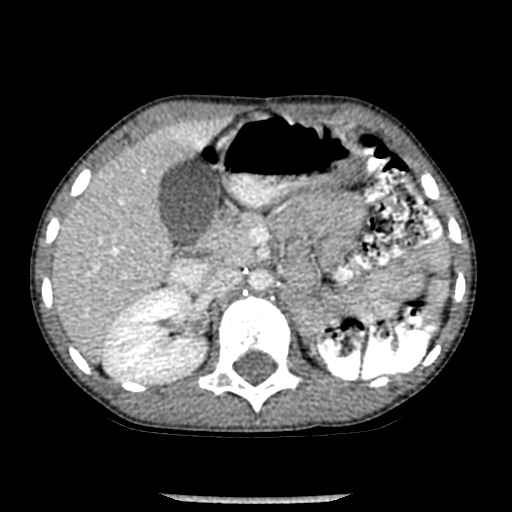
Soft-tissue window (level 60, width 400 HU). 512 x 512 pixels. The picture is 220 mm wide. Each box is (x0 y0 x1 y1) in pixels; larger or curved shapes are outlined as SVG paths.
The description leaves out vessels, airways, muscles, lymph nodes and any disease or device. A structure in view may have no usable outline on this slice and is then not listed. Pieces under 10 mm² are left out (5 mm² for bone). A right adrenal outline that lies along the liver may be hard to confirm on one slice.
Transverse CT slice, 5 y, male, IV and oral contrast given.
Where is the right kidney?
Outline M163 287L186 292L197 308L207 342L202 360L191 372L168 383H140L110 375L102 363L104 340L110 324L126 306Z; 14.5 cm².
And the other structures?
Liver: outline M213 115L232 117L194 153L172 163L159 174L157 213L172 245L161 281L115 313L105 330L99 359L92 364L69 336L55 304L52 270L62 224L98 172L129 145L166 124Z; 34.5 cm²
Gallbladder: outline M189 160L200 162L216 176L220 193L206 230L191 241L179 242L173 239L164 227L159 206V186L162 176L168 169Z; 7.3 cm²
Duodenum: outline M227 200L232 202L237 208L236 219L228 230L217 234L209 242L211 269L204 285L193 293L181 287L169 285L167 282L168 275L176 253L199 241L206 234L221 205Z; 4.5 cm²
Large intestine: (199 143 220 166); outline M408 296L423 297L428 313L427 349L414 368L400 374L345 380L331 374L320 364L312 343L327 324L345 314H355L365 320L386 318Z; outline M367 131L383 138L404 158L441 221L444 233L437 241L369 273L337 279L336 272L366 218L364 186L368 172L360 149V135Z; 28.3 cm²
Pancreas: outline M248 214L258 215L263 219V224L260 227L252 228L244 237L249 248L254 254V262L251 266L243 269L233 270L223 268L218 262L212 241L218 236L235 229L241 218Z; 3.0 cm²
Stomach: outline M259 113L316 117L344 125L357 144L362 170L359 176L345 185L297 189L263 209L241 204L224 187L222 154L232 128L244 117Z; 18.9 cm²
Spinal canal: (237 350 272 383)
Small intestine: outline M316 190H349L363 197V222L332 274L335 280L363 278L443 239L449 244L451 263L448 269L429 275L420 294L404 296L387 315L340 314L322 325L311 343L307 344L278 288L267 214L294 193Z; 25.9 cm²
Spleen: (428 274 449 308); 1.0 cm²
Bones: (42 278 52 307); (46 218 59 242); (69 348 90 373); (71 169 90 196); (122 380 144 392); outline M249 298L270 303L285 318L290 336L285 364L287 370L299 379L293 388H283L268 396L258 410L247 398L235 392L225 390L215 394L210 389L200 387L198 381L216 369L220 355L219 328L225 311L235 301Z with a hole M249 347L267 352L280 365L255 387L231 368L236 358Z; (371 377 388 386); (421 173 438 199); (423 345 440 365); (448 218 461 242); (454 273 465 301)
Skin surface: outline M178 94L348 96L387 111L416 137L441 169L461 203L473 238L477 270L475 298L461 340L443 368L419 392L375 419L344 427L271 433L180 431L147 427L118 417L84 392L62 369L42 336L30 294L31 250L42 212L66 172L106 130L136 108Z